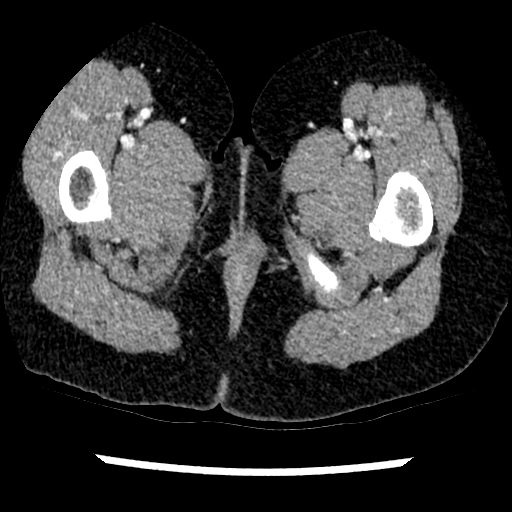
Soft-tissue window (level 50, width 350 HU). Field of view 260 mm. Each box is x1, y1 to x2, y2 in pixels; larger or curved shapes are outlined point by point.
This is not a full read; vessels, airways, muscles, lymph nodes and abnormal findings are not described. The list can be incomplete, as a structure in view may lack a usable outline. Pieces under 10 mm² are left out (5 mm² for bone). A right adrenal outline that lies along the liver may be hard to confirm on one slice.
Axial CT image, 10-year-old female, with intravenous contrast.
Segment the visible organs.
- Left proximal femur: outline [398, 171, 407, 172, 417, 178, 425, 188, 431, 202, 433, 211, 431, 233, 427, 240, 418, 246, 380, 242, 374, 240, 369, 234, 369, 223, 385, 191, 388, 179]
- Other bones: outline [81, 151, 93, 152, 106, 174, 108, 205, 111, 214, 102, 220, 72, 221, 65, 214, 59, 200, 58, 188, 62, 168, 72, 156]; outline [311, 254, 334, 274, 337, 282, 334, 288, 331, 288, 328, 291, 316, 280, 308, 261, 308, 257]
- Skin surface: outline [148, 26, 161, 26, 176, 32, 212, 60, 229, 90, 240, 129, 246, 126, 256, 99, 279, 68, 318, 44, 353, 32, 371, 31, 390, 39, 418, 59, 446, 86, 479, 133, 510, 211, 510, 299, 486, 344, 465, 369, 445, 383, 416, 395, 330, 419, 276, 423, 242, 419, 216, 410, 115, 403, 44, 377, 26, 364, 1, 300, 1, 211, 14, 173, 39, 120, 71, 79, 113, 44]